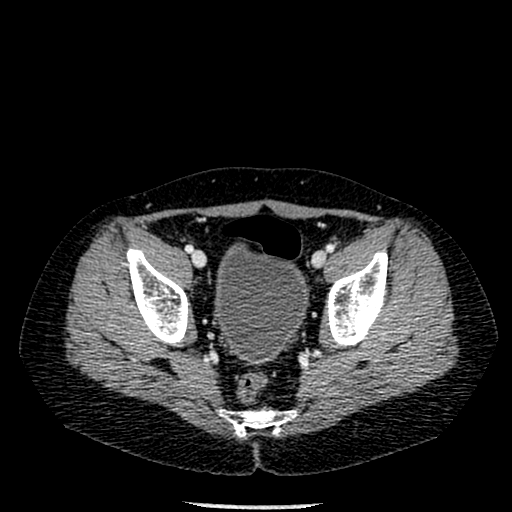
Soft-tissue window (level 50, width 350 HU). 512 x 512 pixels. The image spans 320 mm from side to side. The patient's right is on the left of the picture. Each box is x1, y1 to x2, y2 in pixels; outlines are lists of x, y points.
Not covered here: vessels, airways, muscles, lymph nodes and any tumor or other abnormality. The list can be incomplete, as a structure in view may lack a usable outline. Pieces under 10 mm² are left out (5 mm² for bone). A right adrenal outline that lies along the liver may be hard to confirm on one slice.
Pediatric CT, axial slice, male aged 11, with intravenous contrast.
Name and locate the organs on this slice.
Bladder: outline [237, 246, 290, 263, 305, 282, 307, 306, 301, 324, 285, 348, 265, 363, 240, 359, 225, 342, 218, 325, 218, 269, 226, 252]
Large bowel: outline [255, 213, 276, 214, 298, 226, 303, 232, 305, 242, 302, 256, 297, 260, 273, 256, 262, 251, 255, 243, 219, 234, 218, 228, 220, 225, 230, 218]
Rectum: outline [249, 372, 256, 372, 261, 374, 266, 382, 259, 397, 250, 404, 244, 404, 240, 402, 236, 396, 236, 383, 244, 374]
Bone: outline [131, 249, 139, 250, 156, 271, 183, 291, 188, 311, 186, 329, 179, 341, 173, 343, 164, 341, 145, 322, 138, 308, 132, 286, 130, 263, 127, 257, 127, 253]; outline [224, 409, 241, 412, 259, 412, 262, 410, 271, 410, 279, 413, 292, 412, 294, 416, 290, 421, 289, 420, 281, 423, 278, 426, 279, 431, 277, 434, 273, 432, 275, 429, 274, 425, 267, 425, 264, 427, 251, 427, 249, 425, 246, 425, 244, 427, 245, 434, 239, 435, 233, 427, 223, 420, 222, 412]; outline [378, 252, 383, 252, 387, 256, 382, 304, 367, 333, 360, 340, 353, 344, 341, 344, 333, 337, 329, 325, 329, 293, 338, 280, 362, 270]
Body surface (skin): outline [235, 166, 309, 168, 349, 178, 422, 211, 461, 248, 491, 307, 495, 343, 472, 391, 433, 438, 373, 461, 328, 473, 214, 475, 153, 463, 99, 443, 69, 428, 49, 406, 22, 358, 20, 331, 38, 278, 62, 238, 82, 217, 102, 204, 196, 172]